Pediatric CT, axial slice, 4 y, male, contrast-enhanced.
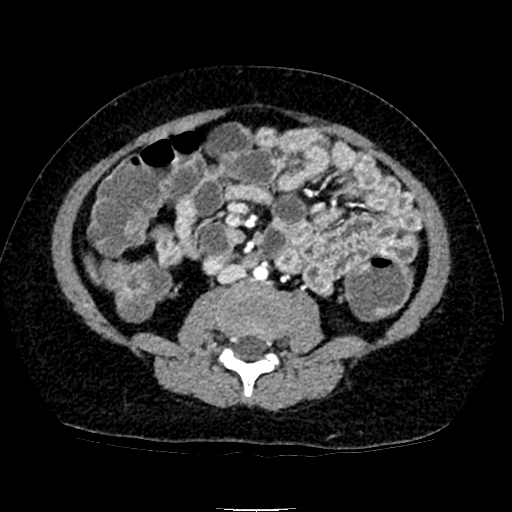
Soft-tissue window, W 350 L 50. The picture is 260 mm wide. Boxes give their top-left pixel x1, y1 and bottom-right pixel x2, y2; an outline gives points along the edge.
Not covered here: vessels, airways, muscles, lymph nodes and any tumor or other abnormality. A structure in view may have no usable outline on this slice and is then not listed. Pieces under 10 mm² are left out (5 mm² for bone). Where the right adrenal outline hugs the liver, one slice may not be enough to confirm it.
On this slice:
[{"structure": "liver", "location": ["x1=84 y1=256 x2=99 y2=285"]},
{"structure": "large intestine", "location": ["outline [194, 128, 206, 134, 201, 149, 174, 166, 163, 200, 145, 230, 144, 241, 119, 256, 130, 262, 151, 258, 164, 265, 172, 278, 171, 288, 156, 300, 152, 312, 145, 319, 133, 323, 116, 312, 113, 294, 100, 280, 101, 257, 88, 240, 87, 227, 97, 188, 130, 154, 151, 142]", "outline [375, 256, 394, 258, 405, 263, 412, 274, 412, 286, 407, 299, 395, 312, 380, 320, 365, 321, 356, 317, 350, 309, 344, 284, 347, 274, 359, 261]"]},
{"structure": "small intestine", "location": ["outline [232, 121, 242, 124, 252, 133, 260, 127, 273, 127, 279, 131, 311, 127, 331, 140, 341, 141, 355, 151, 372, 156, 382, 173, 393, 176, 412, 195, 421, 216, 422, 228, 417, 235, 415, 258, 407, 262, 384, 254, 363, 257, 337, 277, 332, 292, 323, 296, 308, 287, 299, 273, 279, 271, 268, 259, 247, 269, 241, 259, 257, 248, 257, 238, 269, 223, 271, 212, 265, 204, 256, 201, 226, 201, 215, 212, 198, 216, 192, 226, 196, 242, 201, 228, 211, 222, 244, 233, 243, 240, 234, 246, 232, 260, 218, 273, 204, 273, 199, 259, 185, 257, 176, 265, 161, 261, 155, 242, 148, 241, 147, 234, 158, 224, 172, 227, 175, 223, 176, 210, 167, 207, 165, 199, 176, 166, 196, 154, 200, 154, 206, 164, 213, 164, 216, 159, 204, 149, 204, 144, 215, 128]"]},
{"structure": "bones", "location": ["outline [226, 349, 229, 349, 236, 359, 247, 364, 266, 359, 266, 356, 268, 354, 273, 354, 278, 362, 270, 371, 262, 372, 257, 376, 253, 382, 251, 393, 247, 396, 244, 393, 244, 383, 241, 376, 235, 370, 226, 367, 224, 363, 220, 360, 220, 356]"]},
{"structure": "skin surface", "location": ["outline [219, 64, 298, 68, 332, 75, 361, 86, 414, 122, 460, 180, 480, 222, 493, 261, 501, 292, 502, 317, 495, 343, 478, 380, 453, 417, 432, 435, 408, 445, 362, 452, 125, 439, 70, 426, 55, 413, 36, 385, 22, 358, 1, 300, 0, 271, 1, 243, 30, 188, 64, 141, 115, 97, 166, 74]"]}]